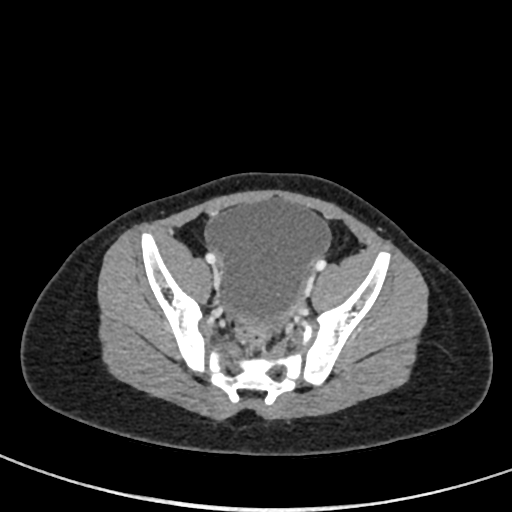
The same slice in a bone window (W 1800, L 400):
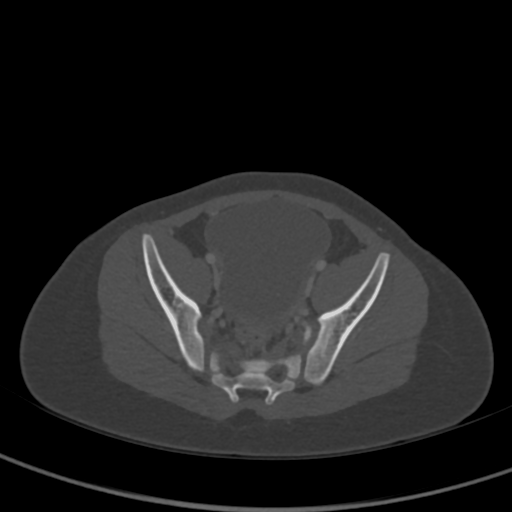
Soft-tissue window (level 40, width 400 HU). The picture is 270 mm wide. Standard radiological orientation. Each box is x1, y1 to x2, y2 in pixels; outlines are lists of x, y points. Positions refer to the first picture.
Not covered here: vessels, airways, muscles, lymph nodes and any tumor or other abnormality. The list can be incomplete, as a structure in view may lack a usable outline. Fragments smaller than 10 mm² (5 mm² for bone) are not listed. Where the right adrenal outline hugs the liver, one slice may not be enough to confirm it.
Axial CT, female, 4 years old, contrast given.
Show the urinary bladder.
Outline [268, 199, 289, 201, 313, 212, 326, 224, 329, 244, 312, 263, 299, 296, 285, 312, 267, 321, 247, 323, 228, 309, 222, 258, 206, 242, 204, 229, 212, 218, 222, 212].
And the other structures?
Large intestine: x1=235 y1=325 x2=264 y2=349
Uterus and cervix: x1=262 y1=324 x2=276 y2=339
Bones: outline [145, 233, 153, 238, 166, 269, 178, 287, 199, 307, 201, 317, 197, 321, 197, 329, 203, 339, 202, 371, 191, 368, 181, 354, 168, 319, 149, 284, 142, 253, 142, 235]; outline [212, 353, 217, 355, 219, 372, 227, 378, 233, 378, 241, 374, 244, 371, 241, 363, 244, 361, 262, 359, 276, 361, 298, 354, 301, 359, 299, 374, 292, 380, 294, 383, 293, 387, 290, 390, 280, 393, 270, 404, 267, 404, 265, 401, 268, 392, 265, 389, 255, 387, 237, 388, 235, 392, 238, 400, 234, 402, 222, 388, 212, 382, 213, 372, 210, 369, 210, 356] with a hole [275, 363, 282, 363, 288, 368, 287, 377, 279, 384, 272, 381, 264, 373]; outline [380, 252, 388, 253, 389, 261, 374, 302, 347, 337, 326, 377, 319, 384, 306, 380, 304, 377, 306, 357, 320, 328, 318, 317, 325, 311, 341, 305, 360, 286]; x1=304 y1=325 x2=311 y2=341
Skin surface: outline [244, 172, 309, 174, 349, 189, 389, 217, 462, 282, 483, 317, 492, 348, 490, 384, 483, 400, 470, 415, 440, 433, 374, 450, 325, 457, 259, 459, 184, 453, 123, 440, 68, 421, 53, 413, 33, 395, 21, 368, 22, 333, 35, 301, 70, 253, 98, 229, 137, 206, 216, 178]